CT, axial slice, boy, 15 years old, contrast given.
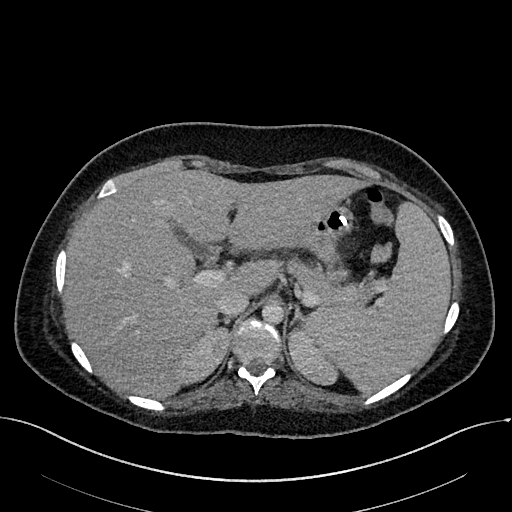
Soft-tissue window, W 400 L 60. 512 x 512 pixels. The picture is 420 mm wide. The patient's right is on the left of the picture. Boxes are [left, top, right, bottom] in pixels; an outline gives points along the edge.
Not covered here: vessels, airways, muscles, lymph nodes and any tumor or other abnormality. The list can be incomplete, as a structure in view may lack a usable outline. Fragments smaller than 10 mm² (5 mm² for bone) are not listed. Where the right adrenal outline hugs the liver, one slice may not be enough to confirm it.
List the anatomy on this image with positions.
The liver is at outline 182,169 202,170 241,184 270,183 309,175 355,178 372,183 321,213 304,239 290,248 244,248 229,238 200,240 194,238 189,228 179,220 170,216 165,218 173,238 193,255 195,268 191,279 204,288 217,287 246,262 273,260 279,263 279,269 271,283 255,295 234,289 219,296 216,302 217,322 190,343 177,360 179,390 166,399 158,400 123,393 107,385 72,338 64,301 66,256 74,229 87,209 145,178; outline 213,245 220,246 223,250 219,254 219,260 217,265 213,268 210,268 203,265 205,263 208,263 213,258; 238.5 cm². Gallbladder at outline 168,218 182,224 188,230 190,236 194,240 209,246 212,249 211,258 206,262 200,260 187,245 180,242 171,231 167,222; 5.0 cm². Right kidney: [178, 326, 229, 385]; 12.6 cm². Right adrenal gland: [220, 316, 231, 323]. The duodenum is at [229, 248, 240, 256]. The spinal canal is at [248, 359, 266, 375]. Pancreas: outline 293,256 305,258 320,264 324,269 326,278 332,284 353,286 361,289 366,283 371,282 374,289 374,297 364,307 357,309 324,305 324,300 321,296 304,289 298,280 288,272 287,263; 14.5 cm². Left adrenal gland: outline 295,303 300,307 301,313 305,316 305,319 298,319 289,328 288,324 294,317 295,313; 1.2 cm². Left kidney: outline 297,326 305,331 336,367 338,377 335,382 328,385 317,384 303,377 296,369 290,355 288,335 291,330; 11.9 cm². The stomach is at outline 340,206 347,208 352,213 354,226 352,232 342,237 337,245 339,254 349,267 350,279 346,283 336,284 328,278 325,263 299,246 306,239 314,223 323,213; 16.0 cm². The spleen is at outline 404,201 413,202 427,214 444,244 450,272 447,311 440,333 427,353 405,374 374,393 364,394 300,324 308,314 321,307 361,310 384,305 384,296 401,247 395,228 398,207; 90.5 cm². The small intestine is at [339, 236, 359, 259]; 2.4 cm². The large intestine is at [365, 187, 395, 227]; [370, 240, 392, 264]; 8.4 cm². Bones at [56, 252, 65, 290]; outline 74,343 84,353 90,365 91,371 87,370 74,355 72,351 72,344; outline 109,181 112,182 115,191 107,195 99,196 101,191; outline 131,396 155,400 162,406 162,409 150,409 137,405 131,401; outline 241,367 243,367 251,376 254,377 263,375 268,368 271,368 274,371 274,374 262,383 256,394 254,392 254,386 247,379 241,377 238,374 238,370; [250, 320, 261, 327]; [264, 324, 277, 338]; outline 407,374 409,374 409,378 407,381 395,391 380,399 366,403 366,401 369,398; outline 439,217 443,218 451,229 453,237 453,243 451,244 446,239 441,230; outline 454,303 457,304 458,307 457,317 452,326 447,331 445,331 444,330 446,318 451,306. Skin surface at outline 176,122 354,126 392,138 428,162 465,207 489,267 495,325 489,348 477,368 442,395 382,423 352,433 311,439 233,433 156,433 105,415 65,395 39,377 26,364 16,345 14,311 24,265 40,227 68,183 99,152 137,132.